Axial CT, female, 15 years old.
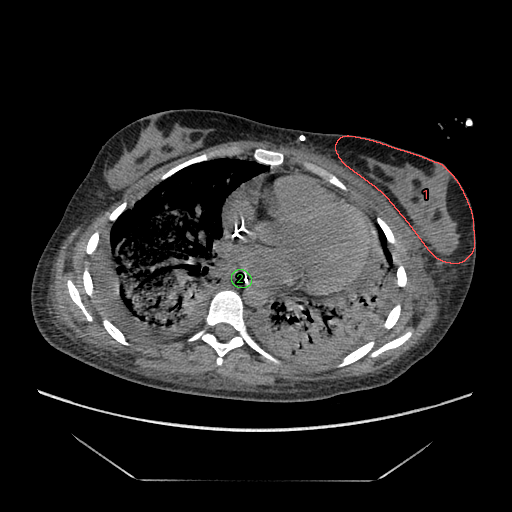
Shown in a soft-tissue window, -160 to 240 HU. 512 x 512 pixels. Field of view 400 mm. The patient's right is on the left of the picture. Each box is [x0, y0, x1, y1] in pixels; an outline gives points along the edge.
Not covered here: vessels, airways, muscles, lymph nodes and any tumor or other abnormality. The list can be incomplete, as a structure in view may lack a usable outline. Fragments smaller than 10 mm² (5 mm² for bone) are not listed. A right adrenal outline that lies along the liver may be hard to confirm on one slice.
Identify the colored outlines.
1: left breast
2: esophagus
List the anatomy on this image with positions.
| Label | Position |
|---|---|
| Spinal canal | [214, 322, 234, 340] |
| Right lung | outline 217,158 253,161 265,166 266,170 242,182 225,199 220,215 222,233 213,241 207,256 198,254 185,258 169,255 151,263 133,257 133,252 128,249 120,252 118,244 112,247 110,231 123,212 183,168 with a hole 200,230 206,234 204,246 197,240 |
| Left lung | [379, 234, 390, 260] |
| Heart | outline 280,171 296,172 319,182 364,214 370,233 369,255 361,274 346,288 315,296 268,285 254,278 248,268 228,262 221,256 217,243 224,236 222,211 227,197 257,176 |
| Esophagus | [231, 269, 251, 287] |
| Right breast | outline 176,110 211,111 243,118 248,122 249,134 165,163 117,194 101,190 92,178 91,168 104,145 138,120 |
| Left breast | outline 347,135 380,142 438,162 454,176 473,218 474,248 464,261 450,263 436,258 389,200 341,161 335,144 340,137 |
| Bones | outline 68,282 71,282 77,290 81,304 85,311 91,317 91,319 87,318 82,309 70,296 68,290; [83, 272, 92, 294]; [86, 234, 98, 253]; outline 105,321 109,322 122,334 125,343 119,342 108,332 104,326; [110, 204, 125, 219]; outline 200,156 203,156 204,158 199,161 195,161 185,165 170,175 165,177 164,176 173,168; outline 226,291 234,292 239,297 241,301 241,318 243,321 244,331 259,348 271,357 270,359 254,349 245,340 239,346 228,350 221,357 221,362 218,363 217,360 219,355 212,346 201,337 195,339 192,338 197,334 210,334 218,343 227,344 233,338 241,334 226,321 220,321 212,325 208,322 208,315 212,301 217,294; [255, 150, 281, 164]; [331, 178, 343, 187]; outline 369,343 372,343 372,346 367,353 351,363 346,365 342,364 344,359 352,352; outline 407,333 410,334 409,337 400,345 387,349 376,355 373,355 375,351 384,345; [378, 220, 393, 241]; [385, 306, 399, 327]; [397, 267, 406, 285] |
| Skin surface | outline 170,110 212,110 279,128 370,138 415,152 445,166 463,188 471,206 475,226 475,260 463,302 439,342 388,383 318,401 292,402 242,401 147,387 97,369 52,346 40,332 32,311 32,283 40,257 106,142 129,124 |